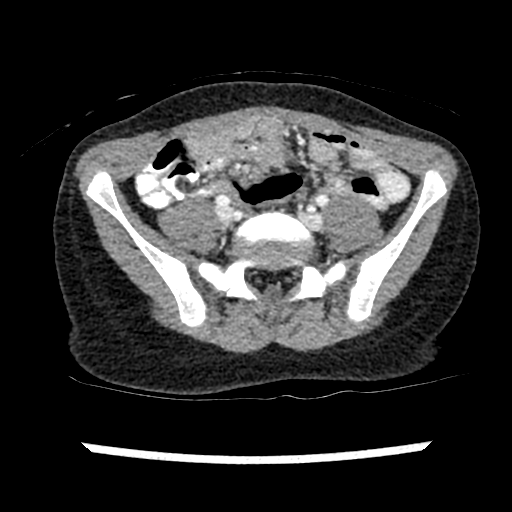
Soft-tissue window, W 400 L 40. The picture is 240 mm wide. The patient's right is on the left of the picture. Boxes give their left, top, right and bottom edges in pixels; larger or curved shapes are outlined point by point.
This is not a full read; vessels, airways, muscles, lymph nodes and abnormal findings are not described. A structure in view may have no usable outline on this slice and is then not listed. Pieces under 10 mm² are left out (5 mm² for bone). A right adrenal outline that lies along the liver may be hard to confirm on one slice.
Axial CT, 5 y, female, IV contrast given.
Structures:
Small intestine: outline (261, 113) (283, 122) (282, 138) (291, 158) (287, 167) (250, 177) (232, 175) (228, 181) (236, 201) (217, 194) (186, 199) (157, 210) (139, 199) (134, 176) (161, 143) (179, 134) (223, 128); outline (311, 129) (344, 134) (373, 150) (410, 179) (411, 190) (408, 198) (379, 212) (361, 197) (328, 189) (324, 183) (324, 175) (332, 171) (349, 174) (350, 164) (344, 155) (329, 164) (313, 162) (308, 156) (307, 134)
Large intestine: outline (280, 170) (293, 170) (303, 175) (306, 181) (306, 187) (300, 199) (257, 209) (248, 209) (241, 205) (230, 181) (232, 178) (235, 177) (242, 180) (263, 176)
Bones: outline (99, 172) (105, 172) (110, 177) (118, 205) (137, 233) (148, 243) (179, 260) (185, 266) (189, 280) (205, 306) (205, 317) (200, 324) (190, 326) (181, 320) (174, 295) (130, 233) (116, 217) (86, 193) (94, 176); outline (239, 261) (249, 261) (252, 263) (251, 265) (247, 265) (243, 269) (243, 279) (247, 288) (255, 298) (248, 299) (245, 297) (227, 295) (226, 290) (218, 289) (210, 281) (201, 275) (198, 269) (202, 263) (207, 263) (216, 266) (223, 273) (232, 264); outline (274, 212) (287, 215) (301, 222) (308, 231) (309, 237) (306, 239) (300, 239) (298, 241) (286, 241) (274, 238) (261, 238) (255, 241) (250, 241) (244, 236) (237, 234) (238, 229) (250, 218) (265, 213); outline (338, 263) (342, 263) (345, 267) (344, 274) (339, 279) (336, 279) (331, 283) (327, 283) (320, 296) (293, 298) (301, 289) (302, 272) (305, 267) (312, 267) (316, 269) (323, 277) (331, 268); outline (430, 170) (437, 172) (443, 180) (445, 193) (426, 209) (413, 227) (404, 246) (383, 277) (374, 296) (369, 315) (359, 321) (352, 319) (347, 312) (350, 293) (356, 283) (362, 262) (385, 247) (406, 224) (418, 203) (426, 173)
Skin surface: outline (240, 79) (300, 81) (340, 90) (441, 136) (465, 159) (473, 176) (479, 205) (477, 260) (463, 300) (439, 345) (417, 370) (376, 382) (292, 380) (217, 394) (173, 395) (108, 383) (90, 375) (74, 358) (53, 245) (55, 205) (70, 154) (92, 132) (172, 94) (211, 82)